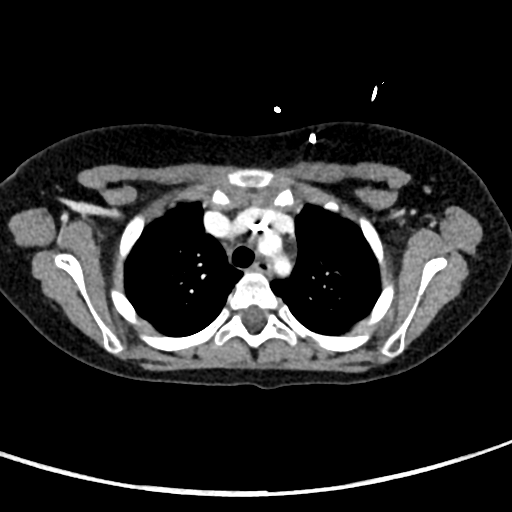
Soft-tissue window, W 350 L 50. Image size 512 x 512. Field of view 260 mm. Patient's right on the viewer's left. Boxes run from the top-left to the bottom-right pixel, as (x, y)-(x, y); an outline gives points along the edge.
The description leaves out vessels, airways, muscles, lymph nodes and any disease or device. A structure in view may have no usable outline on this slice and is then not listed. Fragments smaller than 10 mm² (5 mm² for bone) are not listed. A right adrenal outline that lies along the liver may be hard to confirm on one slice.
Transverse CT slice, girl, 5 years old, with contrast.
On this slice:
Right lung: outline (195, 202) (201, 206) (203, 230) (218, 242) (229, 262) (241, 246) (252, 252) (253, 259) (247, 266) (239, 268) (241, 276) (211, 322) (189, 335) (167, 335) (142, 317) (131, 303) (125, 288) (124, 268) (145, 228) (179, 205)
Vertebral canal: outline (252, 305) (259, 307) (265, 315) (265, 323) (263, 327) (256, 332) (250, 331) (243, 321) (243, 317) (246, 310)
Esophagus: (254, 260)-(272, 275)
Left lung: outline (307, 204) (355, 224) (377, 262) (379, 294) (373, 306) (364, 317) (336, 334) (309, 329) (273, 290) (274, 281) (288, 278) (296, 264) (295, 220)
Bone: outline (61, 254) (70, 255) (78, 262) (82, 272) (85, 292) (89, 298) (89, 301) (103, 324) (118, 341) (121, 347) (120, 350) (109, 350) (104, 345) (104, 334) (78, 285) (68, 272) (63, 268) (57, 266) (55, 263) (56, 256); outline (114, 291) (120, 293) (133, 308) (135, 318) (134, 322) (126, 319) (117, 310) (112, 298) (112, 293); outline (136, 218) (142, 220) (143, 226) (139, 235) (126, 253) (122, 255) (120, 252) (122, 236) (128, 225); outline (225, 309) (227, 311) (227, 316) (223, 322) (212, 335) (201, 343) (177, 350) (165, 350) (150, 345) (143, 338) (144, 336) (171, 338) (182, 338) (191, 336) (207, 327); (213, 190)-(228, 204); outline (284, 306) (301, 325) (315, 334) (332, 337) (366, 335) (367, 338) (358, 346) (345, 351) (327, 349) (321, 346) (310, 335) (306, 334) (302, 336) (297, 333) (295, 335) (295, 343) (293, 344) (281, 337) (269, 337) (254, 346) (239, 335) (233, 335) (219, 345) (216, 343) (215, 338) (217, 333) (235, 315) (239, 316) (246, 331) (253, 336) (263, 330) (270, 315) (275, 316) (291, 330) (290, 325) (280, 315) (280, 309); outline (240, 171) (264, 172) (271, 174) (271, 177) (263, 187) (250, 187) (232, 183) (230, 181) (230, 175); outline (247, 273) (257, 273) (264, 277) (267, 281) (270, 291) (277, 302) (274, 307) (263, 308) (256, 303) (251, 303) (246, 307) (232, 307) (229, 299) (230, 297) (234, 296) (238, 283); (274, 190)-(292, 205); (360, 220)-(382, 260); outline (388, 287) (390, 287) (392, 290) (392, 298) (390, 304) (385, 313) (377, 321) (370, 323) (369, 322) (372, 317) (374, 307) (382, 292); outline (436, 258) (443, 258) (446, 261) (446, 264) (443, 268) (438, 270) (431, 277) (419, 297) (415, 311) (403, 334) (402, 350) (392, 357) (383, 353) (381, 349) (384, 342) (388, 340) (401, 327) (412, 309) (416, 300) (418, 290) (420, 288) (423, 269) (425, 265) (430, 260)
Body surface (skin): outline (331, 121) (384, 124) (436, 142) (475, 171) (510, 219) (510, 277) (456, 338) (419, 365) (397, 375) (355, 384) (263, 388) (134, 380) (101, 371) (63, 352) (1, 298) (1, 177) (47, 146) (78, 132) (117, 124) (162, 123) (248, 135)